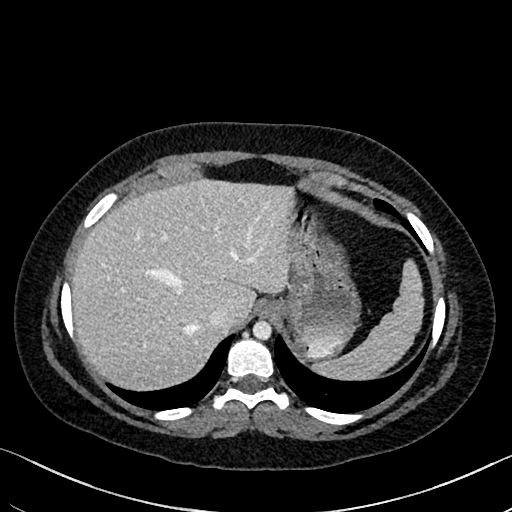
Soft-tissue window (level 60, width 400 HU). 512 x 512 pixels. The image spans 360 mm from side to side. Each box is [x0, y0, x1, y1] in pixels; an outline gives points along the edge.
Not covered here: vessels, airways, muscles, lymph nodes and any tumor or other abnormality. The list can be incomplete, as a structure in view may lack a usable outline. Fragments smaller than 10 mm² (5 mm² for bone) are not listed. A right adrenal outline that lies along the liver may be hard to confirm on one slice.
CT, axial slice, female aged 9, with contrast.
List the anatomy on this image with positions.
The spinal canal is at [238, 374, 260, 393]. The right lung is at outline 228,337 231,340 219,376 202,397 188,405 168,409 151,409 131,403 115,391 115,389 119,389 127,392 157,392 188,382 203,370 214,351. Left lung: outline 278,338 304,368 316,376 338,382 383,380 397,374 418,357 420,359 413,372 390,395 364,409 341,413 307,403 288,384 276,364; [376, 201, 393, 213]. Esophagus: [257, 302, 273, 317]. Liver: outline 203,179 295,189 285,284 276,294 260,292 241,320 236,320 229,306 215,308 209,314 208,322 222,330 223,336 200,369 184,381 149,390 113,383 86,356 75,325 73,277 81,248 93,229 123,204 158,190. The spleen is at outline 410,258 419,273 423,315 420,328 405,353 387,370 365,379 339,379 313,370 312,364 337,358 360,345 380,323 382,317 393,310 393,303 400,295 403,266. Stomach: outline 298,199 316,211 341,246 360,304 355,331 346,346 335,356 315,361 302,356 288,321 274,310 275,302 285,298 291,289 292,226. Bones: [61, 284, 72, 335]; outline 109,194 113,194 116,197 111,205 96,221 91,225 85,226 84,222 90,211 104,197; [156, 408, 190, 420]; outline 230,388 250,395 266,390 268,388 272,388 277,394 284,394 287,397 288,403 282,409 273,400 262,399 249,408 239,399 229,399 226,400 220,408 216,408 214,406 215,399 217,397 224,395; [228, 340, 272, 377]; outline 307,408 315,408 335,414 358,415 360,417 347,423 332,424 314,417 306,410; outline 409,213 414,215 429,232 433,243 433,249 431,251 424,244 411,224 408,218; [432, 298, 444, 343]. Skin surface: outline 196,122 306,124 354,132 395,152 433,187 473,242 491,286 495,308 493,342 483,373 472,393 450,418 408,445 330,467 236,471 174,463 113,445 71,427 42,404 24,374 14,334 18,277 38,229 70,188 111,151 142,134.